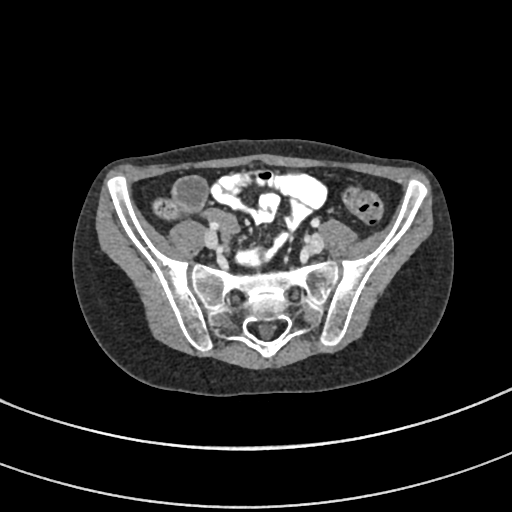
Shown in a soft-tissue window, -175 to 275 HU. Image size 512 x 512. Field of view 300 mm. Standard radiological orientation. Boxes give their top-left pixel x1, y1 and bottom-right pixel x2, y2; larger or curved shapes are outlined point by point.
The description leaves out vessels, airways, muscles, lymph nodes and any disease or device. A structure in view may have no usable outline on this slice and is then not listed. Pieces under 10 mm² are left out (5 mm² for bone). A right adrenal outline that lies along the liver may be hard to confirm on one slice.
Axial CT, 10-year-old girl, contrast given.
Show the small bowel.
Outline [256, 169, 269, 169, 278, 175, 308, 174, 326, 186, 327, 196, 270, 261, 260, 266, 242, 267, 234, 262, 238, 250, 256, 246, 267, 248, 275, 236, 286, 230, 283, 217, 290, 213, 288, 200, 283, 197, 271, 221, 257, 226, 246, 212, 233, 210, 208, 195, 204, 209, 216, 207, 235, 214, 241, 227, 231, 236, 231, 254, 228, 257, 218, 223, 197, 214, 187, 215, 172, 198, 172, 186, 184, 175, 201, 176, 211, 186, 220, 176].
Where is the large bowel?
At x1=153 y1=198 x2=182 y2=220; x1=341 y1=187 x2=383 y2=225.
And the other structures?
- Bone: outline [117, 176, 124, 178, 132, 209, 153, 246, 166, 257, 187, 264, 185, 272, 187, 287, 201, 311, 209, 333, 208, 349, 201, 350, 188, 340, 154, 268, 124, 229, 108, 188, 109, 180]; outline [323, 262, 336, 266, 337, 279, 327, 295, 319, 323, 312, 331, 294, 335, 267, 357, 216, 328, 192, 279, 197, 265, 224, 270, 233, 276, 255, 276, 290, 272] with a hole [290, 284, 300, 285, 308, 291, 308, 299, 297, 308, 283, 296] with a hole [234, 287, 247, 292, 248, 302, 239, 310, 227, 311, 221, 305, 221, 297] with a hole [263, 317, 284, 318, 288, 327, 273, 341, 258, 340, 245, 327, 249, 321]; outline [412, 180, 420, 182, 425, 187, 426, 193, 411, 223, 370, 273, 357, 298, 342, 337, 333, 345, 324, 344, 321, 338, 336, 286, 343, 276, 343, 262, 363, 258, 382, 243, 398, 217, 408, 185]
- Body surface (skin): outline [270, 138, 312, 140, 386, 159, 408, 160, 420, 164, 433, 175, 445, 198, 453, 233, 451, 288, 435, 330, 421, 349, 394, 371, 364, 383, 330, 391, 213, 397, 167, 391, 137, 381, 123, 371, 94, 338, 74, 286, 74, 233, 92, 183, 108, 165, 123, 158, 222, 140, 263, 141]